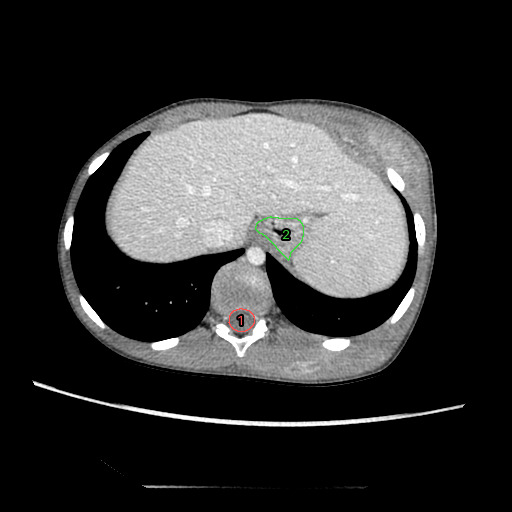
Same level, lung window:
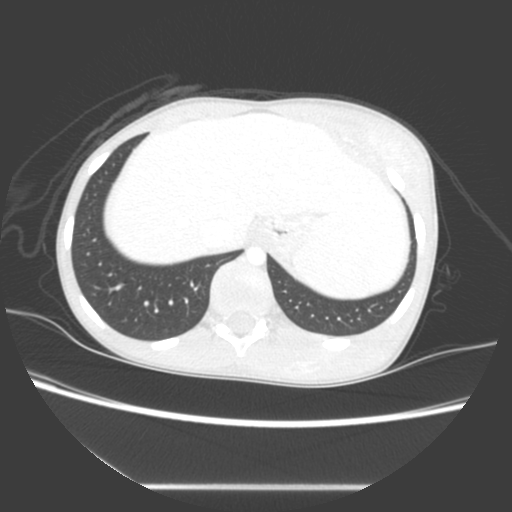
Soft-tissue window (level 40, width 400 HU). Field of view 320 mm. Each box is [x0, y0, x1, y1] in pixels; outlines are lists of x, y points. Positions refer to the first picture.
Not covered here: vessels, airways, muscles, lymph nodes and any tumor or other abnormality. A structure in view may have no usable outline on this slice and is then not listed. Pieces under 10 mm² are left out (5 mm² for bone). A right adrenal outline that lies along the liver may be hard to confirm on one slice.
Pediatric CT, axial slice, 10-year-old male.
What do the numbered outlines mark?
1: spinal canal
2: stomach
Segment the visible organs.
[{"structure": "spinal canal", "location": ["outline 239,308 249,310 254,316 253,325 245,331 237,331 233,329 228,322 230,313 233,310"]},
{"structure": "right lung", "location": ["outline 138,135 143,138 125,160 105,200 103,228 111,243 130,260 143,264 175,264 200,256 234,250 240,252 213,274 209,285 209,304 199,322 184,333 155,341 124,335 96,312 78,286 70,250 74,214 86,183 117,147"], "area": "about 50.2 cm² on this slice"},
{"structure": "left lung", "location": ["outline 409,217 416,242 415,272 409,288 386,319 361,333 327,335 303,329 286,316 274,297 266,269 268,256 296,280 324,296 339,300 366,298 389,290 403,274 410,253"], "area": "about 21.6 cm² on this slice"},
{"structure": "liver", "location": ["outline 251,113 266,113 318,126 349,158 366,166 381,179 397,201 406,236 403,263 392,283 373,291 375,282 368,244 353,224 339,220 311,231 314,222 325,215 323,213 256,215 251,219 239,247 174,261 136,259 119,247 108,229 108,212 122,176 143,144 158,132 185,122 234,118"], "area": "about 120.3 cm² on this slice"},
{"structure": "spleen", "location": ["outline 341,223 355,228 365,244 372,277 371,289 365,295 348,297 327,293 303,278 294,265 296,252 308,237"], "area": "about 17.0 cm² on this slice"},
{"structure": "stomach", "location": ["outline 270,216 279,218 297,218 303,225 302,240 290,253 288,260 264,235 259,233 255,229 256,223 258,221"], "area": "about 5.1 cm² on this slice"},
{"structure": "skeleton", "location": ["[64, 218, 72, 248]", "outline 80,297 82,297 95,312 102,322 104,326 103,327 99,326 84,311 80,302", "[88, 153, 107, 173]", "[152, 338, 178, 350]", "outline 261,319 265,322 267,329 264,332 263,336 252,342 245,349 243,355 241,356 238,355 236,349 230,342 216,332 216,326 221,323 229,329 227,333 229,335 241,339 249,335 250,336 256,324", "outline 327,339 346,339 349,341 349,344 342,350 329,350 323,346 323,343", "[387, 168, 404, 190]", "outline 412,288 414,293 410,304 402,315 395,322 392,323 391,318 407,293", "outline 416,214 418,214 422,219 425,229 425,237 423,244 421,246 418,243 416,237 414,221 414,217"]},
{"structure": "outer skin contour", "location": ["outline 192,98 252,102 314,98 346,102 393,120 422,146 433,177 437,221 433,264 415,324 401,350 381,371 358,381 318,387 164,371 140,365 112,351 79,319 64,287 58,250 60,227 78,178 99,150 140,119 164,106"]}]